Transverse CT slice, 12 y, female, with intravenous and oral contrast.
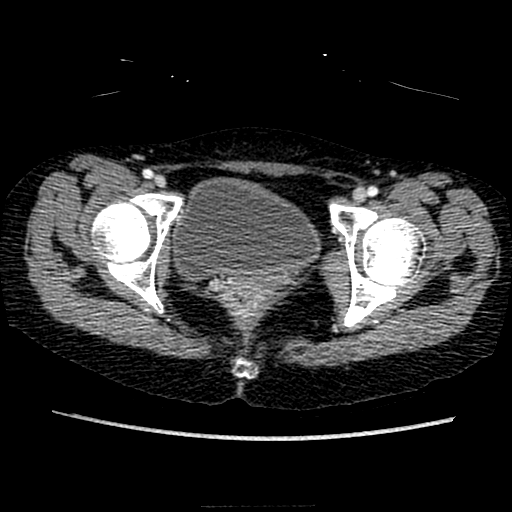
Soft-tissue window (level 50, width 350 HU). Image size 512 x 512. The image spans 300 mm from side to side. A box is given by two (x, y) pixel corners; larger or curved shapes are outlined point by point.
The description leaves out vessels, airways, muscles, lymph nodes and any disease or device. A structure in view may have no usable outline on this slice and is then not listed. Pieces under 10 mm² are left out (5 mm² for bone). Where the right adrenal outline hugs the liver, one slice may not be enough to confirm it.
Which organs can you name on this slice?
Bladder, rectum, head of the right femur and head of the left femur.
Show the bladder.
Outline (210, 178) (251, 182) (295, 207) (317, 233) (320, 249) (316, 258) (296, 271) (282, 274) (181, 276) (174, 264) (174, 230) (192, 189).
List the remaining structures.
Rectum: outline (244, 290) (253, 292) (268, 292) (271, 296) (267, 304) (259, 311) (248, 326) (245, 326) (241, 323) (221, 297) (223, 294) (228, 292)
Head of the right femur: outline (116, 204) (128, 204) (135, 207) (145, 221) (148, 231) (148, 241) (145, 248) (137, 256) (127, 261) (116, 261) (103, 257) (97, 252) (92, 238) (91, 230) (96, 216) (104, 209)
Head of the left femur: outline (389, 219) (400, 219) (410, 223) (421, 233) (425, 244) (423, 258) (415, 277) (401, 287) (386, 285) (374, 280) (368, 275) (363, 264) (362, 248) (366, 233) (377, 223)
Remaining bones: outline (146, 193) (173, 195) (180, 198) (181, 201) (176, 216) (169, 223) (154, 266) (153, 284) (155, 293) (162, 305) (157, 307) (162, 310) (161, 312) (135, 290) (115, 278) (108, 269) (110, 262) (120, 265) (124, 262) (127, 264) (134, 262) (143, 263) (153, 253) (158, 238) (157, 216) (151, 215) (141, 206) (131, 201) (137, 195); outline (333, 203) (350, 207) (362, 207) (376, 213) (377, 217) (367, 227) (357, 230) (353, 244) (354, 264) (357, 272) (363, 278) (369, 277) (380, 284) (393, 287) (396, 294) (390, 300) (378, 305) (352, 326) (344, 324) (344, 318) (352, 298) (352, 283) (345, 236) (331, 221) (330, 207)
Body surface (skin): outline (242, 126) (293, 130) (377, 156) (432, 162) (460, 170) (492, 186) (510, 211) (511, 239) (510, 299) (492, 349) (462, 373) (409, 393) (355, 405) (288, 411) (255, 407) (237, 400) (219, 405) (197, 405) (148, 395) (49, 351) (14, 326) (1, 299) (1, 211) (16, 183) (27, 172) (57, 154) (76, 148) (100, 144) (167, 143)